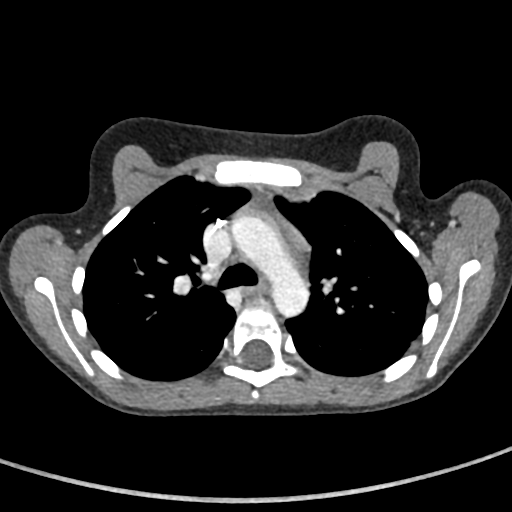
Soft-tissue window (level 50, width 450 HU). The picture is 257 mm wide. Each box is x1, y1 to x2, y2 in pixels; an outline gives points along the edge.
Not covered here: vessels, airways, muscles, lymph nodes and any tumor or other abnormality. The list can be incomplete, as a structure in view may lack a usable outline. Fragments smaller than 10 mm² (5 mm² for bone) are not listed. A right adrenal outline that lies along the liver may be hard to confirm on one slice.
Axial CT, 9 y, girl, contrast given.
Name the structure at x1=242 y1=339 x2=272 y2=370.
Spinal canal.
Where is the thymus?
Outline [252, 190, 262, 192, 272, 198, 276, 209, 303, 235, 310, 247, 309, 251, 302, 254, 294, 253, 288, 246, 276, 221, 268, 212, 255, 207, 245, 206, 245, 204, 253, 197, 251, 192].
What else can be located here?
- Right lung: outline [185, 177, 197, 184, 223, 190, 240, 188, 248, 194, 245, 202, 204, 226, 201, 231, 203, 259, 189, 251, 187, 256, 195, 268, 191, 273, 185, 268, 171, 280, 171, 295, 178, 298, 185, 298, 193, 289, 214, 290, 223, 297, 235, 318, 223, 336, 219, 350, 202, 369, 176, 379, 151, 379, 119, 365, 94, 336, 84, 312, 84, 282, 90, 259, 100, 243, 141, 202, 169, 182] with a hole [155, 252, 172, 263, 169, 266, 158, 264] with a hole [133, 257, 146, 273, 144, 276, 129, 273, 135, 268, 131, 260] with a hole [142, 291, 151, 291, 157, 297, 153, 300, 144, 298]
- Esophagus: x1=241 y1=282 x2=266 y2=297
- Left lung: outline [325, 192, 344, 196, 368, 210, 411, 257, 427, 287, 419, 332, 394, 361, 368, 373, 345, 375, 315, 367, 296, 348, 286, 326, 287, 321, 299, 318, 310, 305, 314, 285, 311, 275, 314, 246, 281, 211, 279, 202, 285, 201, 298, 209, 309, 206] with a hole [324, 263, 330, 273, 337, 273, 340, 279, 334, 291, 322, 301, 317, 282, 326, 274] with a hole [334, 295, 342, 298, 340, 303, 348, 311, 344, 316, 337, 316, 333, 311, 331, 298]
- Skeleton: outline [39, 277, 46, 278, 51, 283, 53, 287, 55, 306, 57, 308, 57, 312, 61, 323, 75, 347, 91, 368, 93, 372, 91, 375, 85, 370, 66, 341, 58, 324, 54, 308, 49, 298, 35, 288, 34, 282]; x1=72 y1=267 x2=84 y2=293; x1=72 y1=309 x2=86 y2=335; outline [94, 350, 100, 351, 115, 364, 118, 369, 118, 373, 120, 376, 119, 377, 117, 378, 109, 375, 95, 362, 92, 357, 92, 351]; x1=103 y1=207 x2=129 y2=233; x1=215 y1=160 x2=301 y2=185; outline [260, 307, 268, 310, 273, 316, 281, 333, 281, 358, 287, 365, 294, 368, 295, 372, 290, 375, 281, 375, 261, 386, 256, 386, 248, 381, 225, 373, 224, 368, 236, 366, 243, 370, 260, 372, 273, 366, 274, 353, 269, 344, 260, 338, 253, 338, 247, 341, 237, 354, 234, 353, 234, 328, 238, 317, 247, 308]; x1=285 y1=337 x2=295 y2=352; outline [412, 355, 415, 357, 415, 361, 405, 373, 391, 381, 387, 381, 385, 379, 386, 370, 390, 366, 402, 358]; x1=395 y1=230 x2=418 y2=255; x1=422 y1=314 x2=437 y2=343; outline [470, 260, 477, 260, 479, 262, 480, 267, 466, 280, 463, 285, 461, 291, 461, 303, 457, 314, 457, 318, 437, 360, 436, 370, 434, 374, 429, 377, 427, 375, 428, 370, 432, 364, 438, 348, 450, 327, 454, 316, 454, 311, 456, 308, 460, 288, 460, 267]; x1=428 y1=282 x2=441 y2=304
- Outer skin contour: outline [365, 115, 390, 118, 407, 129, 417, 145, 421, 181, 429, 192, 438, 194, 463, 182, 482, 180, 510, 193, 510, 299, 476, 348, 431, 393, 402, 405, 364, 413, 135, 415, 101, 403, 75, 384, 39, 351, 1, 303, 1, 233, 30, 216, 66, 212, 77, 207, 88, 190, 94, 147, 113, 125, 131, 118, 149, 117, 234, 130, 303, 133]